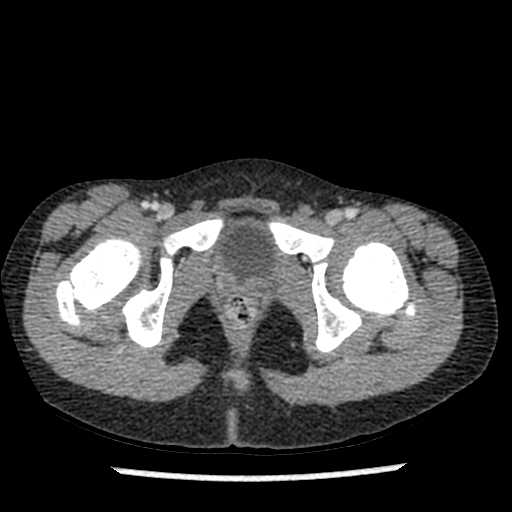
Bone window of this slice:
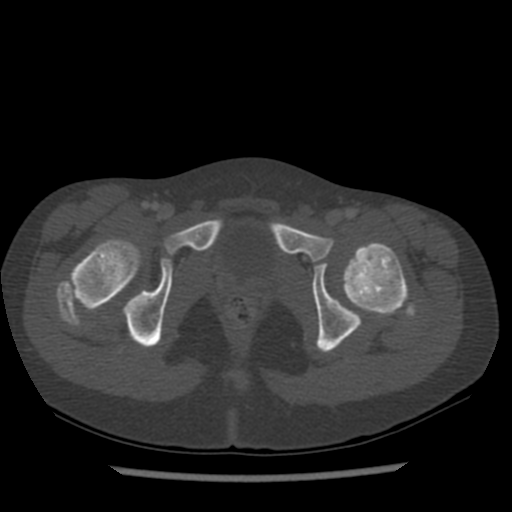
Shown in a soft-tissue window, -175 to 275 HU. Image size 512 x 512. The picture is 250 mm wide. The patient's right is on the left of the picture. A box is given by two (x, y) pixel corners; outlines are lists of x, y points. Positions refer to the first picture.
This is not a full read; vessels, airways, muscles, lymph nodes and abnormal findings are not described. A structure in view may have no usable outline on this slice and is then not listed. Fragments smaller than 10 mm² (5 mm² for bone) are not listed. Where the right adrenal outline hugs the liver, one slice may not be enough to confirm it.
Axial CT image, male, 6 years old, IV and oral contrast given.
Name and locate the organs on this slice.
- Urinary bladder: (221, 221)-(275, 278); about 5.8 cm² on this slice
- Rectum: (218, 289)-(258, 324); about 2.7 cm² on this slice
- Right proximal femur: outline (115, 240) (126, 242) (134, 249) (139, 259) (138, 266) (125, 285) (99, 305) (91, 307) (77, 299) (74, 305) (77, 321) (66, 320) (58, 310) (58, 285) (102, 243); about 8.8 cm² on this slice
- Left proximal femur: outline (374, 243) (388, 247) (397, 257) (405, 279) (405, 295) (415, 305) (415, 312) (412, 315) (404, 316) (398, 311) (382, 312) (364, 308) (356, 304) (345, 292) (341, 283) (341, 274) (346, 263) (356, 248); about 9.0 cm² on this slice
- Other bones: outline (162, 258) (168, 258) (171, 261) (171, 289) (164, 308) (160, 340) (153, 346) (144, 347) (129, 335) (122, 309) (131, 298) (143, 289) (152, 291) (158, 286) (161, 278) (160, 261); outline (214, 219) (220, 220) (221, 225) (214, 242) (207, 249) (198, 251) (188, 245) (182, 245) (171, 255) (168, 253) (164, 242) (166, 238) (170, 235) (197, 223); outline (274, 222) (284, 223) (323, 238) (331, 238) (333, 240) (333, 244) (328, 253) (317, 261) (312, 261) (311, 258) (302, 251) (293, 254) (286, 253) (276, 243) (275, 236) (270, 227); outline (322, 262) (327, 264) (324, 272) (324, 282) (327, 292) (343, 306) (357, 313) (361, 320) (361, 324) (329, 352) (321, 351) (315, 343) (318, 335) (318, 319) (311, 284) (314, 266)
- Outer skin contour: outline (239, 158) (262, 158) (289, 164) (335, 184) (408, 200) (457, 223) (479, 250) (495, 296) (497, 334) (480, 374) (446, 401) (402, 423) (339, 443) (301, 449) (195, 449) (145, 443) (87, 425) (50, 404) (24, 363) (1, 300) (1, 259) (29, 214) (54, 192) (79, 182) (163, 178)